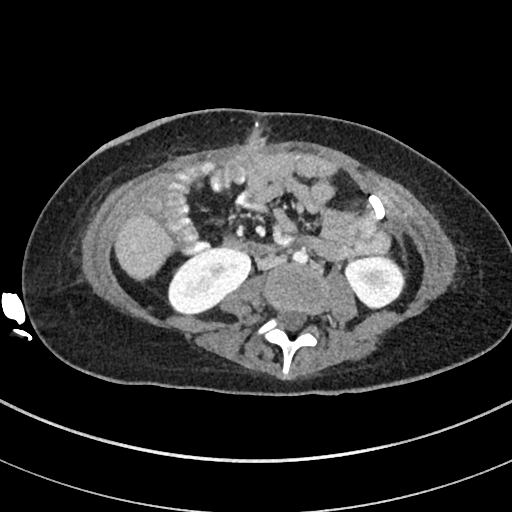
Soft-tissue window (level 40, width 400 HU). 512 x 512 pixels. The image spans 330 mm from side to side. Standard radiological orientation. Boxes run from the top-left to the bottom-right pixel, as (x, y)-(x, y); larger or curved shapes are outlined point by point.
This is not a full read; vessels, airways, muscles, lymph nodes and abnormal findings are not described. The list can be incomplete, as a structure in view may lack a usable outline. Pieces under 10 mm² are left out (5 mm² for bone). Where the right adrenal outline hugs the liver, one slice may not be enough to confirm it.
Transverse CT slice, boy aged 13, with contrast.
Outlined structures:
- Liver: outline (138, 213) (147, 214) (155, 219) (173, 243) (173, 248) (164, 261) (155, 271) (142, 279) (133, 277) (123, 268) (115, 248) (116, 238) (121, 227) (129, 218)
- Small bowel: outline (278, 152) (312, 154) (337, 164) (337, 171) (329, 179) (335, 193) (325, 203) (344, 212) (369, 216) (391, 236) (388, 251) (379, 255) (326, 260) (323, 256) (325, 243) (320, 235) (320, 213) (310, 213) (305, 209) (299, 212) (296, 207) (298, 199) (288, 190) (266, 204) (270, 210) (281, 208) (297, 227) (295, 240) (282, 246) (273, 236) (277, 221) (272, 214) (236, 203) (236, 198) (246, 187) (245, 181) (232, 181) (227, 189) (216, 191) (208, 174) (202, 178) (201, 187) (194, 184) (189, 187) (185, 197) (188, 207) (185, 215) (193, 221) (197, 239) (210, 246) (194, 255) (182, 252) (164, 216) (164, 195) (174, 175) (196, 162) (212, 162) (236, 154)
- Right kidney: outline (216, 248) (235, 250) (249, 257) (250, 268) (244, 280) (219, 302) (203, 311) (197, 313) (178, 311) (171, 304) (168, 295) (169, 285) (175, 273) (194, 256)
- Duodenum: outline (227, 234) (232, 234) (240, 240) (251, 241) (266, 245) (275, 245) (278, 246) (279, 249) (274, 252) (257, 255) (239, 249) (225, 247) (222, 244) (222, 241); outline (304, 235) (311, 235) (321, 239) (323, 243) (321, 254) (317, 253) (309, 245) (305, 243) (296, 242) (296, 240) (299, 237)
- Left kidney: outline (369, 257) (382, 257) (392, 261) (398, 266) (403, 276) (403, 284) (399, 294) (390, 302) (379, 307) (366, 305) (358, 297) (345, 274) (345, 269) (350, 263)
- Bone: outline (272, 320) (275, 322) (275, 325) (272, 328) (281, 330) (291, 342) (295, 341) (301, 335) (306, 333) (310, 334) (316, 340) (316, 343) (312, 346) (300, 346) (295, 350) (291, 356) (289, 369) (287, 373) (284, 373) (283, 371) (284, 352) (281, 346) (277, 343) (269, 341) (265, 336) (267, 333) (266, 332) (261, 333) (259, 331) (265, 324)
- Body surface (skin): outline (211, 108) (299, 112) (347, 120) (384, 132) (439, 164) (487, 209) (510, 238) (510, 333) (478, 358) (443, 373) (412, 383) (335, 395) (240, 395) (203, 389) (129, 385) (94, 377) (62, 361) (37, 335) (27, 315) (28, 303) (23, 297) (24, 253) (41, 211) (68, 176) (107, 142) (159, 118)